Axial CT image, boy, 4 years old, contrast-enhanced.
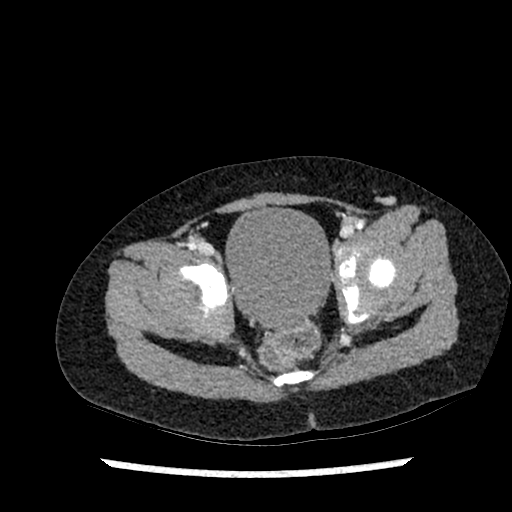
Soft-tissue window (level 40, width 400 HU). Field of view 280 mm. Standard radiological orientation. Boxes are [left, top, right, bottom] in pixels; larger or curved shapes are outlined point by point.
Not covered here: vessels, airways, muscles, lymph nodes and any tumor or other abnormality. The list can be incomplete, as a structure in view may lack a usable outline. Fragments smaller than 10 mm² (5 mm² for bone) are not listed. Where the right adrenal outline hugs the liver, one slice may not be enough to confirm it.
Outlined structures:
The urinary bladder is at outline 265,207 292,208 311,217 325,235 330,256 329,286 323,303 311,313 276,327 261,325 240,311 226,263 226,244 237,219 247,211; 30.7 cm². Rectum at [258, 319, 322, 372]; 7.4 cm². The left femoral head is at [369, 258, 396, 288]; 2.1 cm². Other bones at outline 204,263 213,266 223,276 227,294 227,297 222,304 216,305 213,308 209,308 207,312 203,309 205,305 202,300 202,290 200,286 191,279 185,278 180,271 180,269 184,266 198,266; [274, 372, 312, 385]; [339, 256, 355, 280]; outline 354,285 358,289 358,303 357,307 352,311 352,313 358,317 362,314 366,314 367,316 361,321 353,323 348,320 347,302 345,300 342,290. Skin surface: outline 289,156 344,158 392,172 455,206 480,229 510,273 510,298 491,354 476,382 461,393 390,419 347,429 255,441 212,441 172,433 104,411 80,396 66,379 58,360 56,323 70,280 97,243 138,205 191,176 221,166.